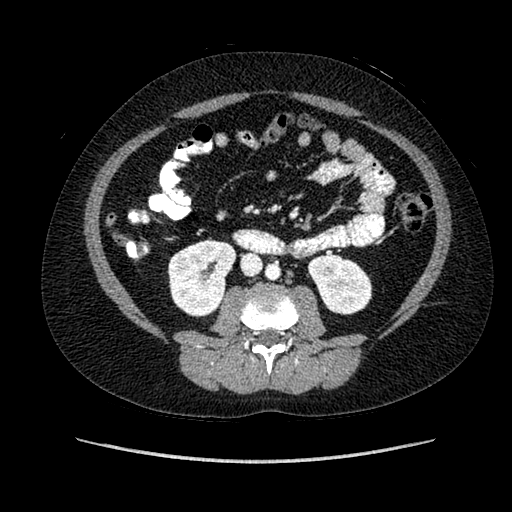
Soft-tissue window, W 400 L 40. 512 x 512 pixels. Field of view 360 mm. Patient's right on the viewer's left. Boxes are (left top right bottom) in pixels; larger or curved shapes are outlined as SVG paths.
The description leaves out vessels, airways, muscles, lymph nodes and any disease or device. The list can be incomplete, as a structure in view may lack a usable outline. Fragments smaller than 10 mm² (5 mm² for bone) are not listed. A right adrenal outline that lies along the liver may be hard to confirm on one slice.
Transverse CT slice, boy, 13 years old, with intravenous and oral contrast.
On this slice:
Large intestine: (104 212 117 225); outline M119 228H124L133 238L146 237L149 241V253L139 260H133L128 257L125 250L113 239L110 234L111 231Z; outline M279 110L305 112L324 120L327 122V126L320 131H314L307 128H299L295 124H291L288 126L287 132L284 135L272 142L264 149H262L258 145L260 137L268 123Z; (394 190 434 233)
Small intestine: outline M204 119L222 128L229 135V139L224 146L214 147L210 152L202 153L182 166L180 187L192 198L191 213L182 220H175L161 211L151 212L147 215L144 225L131 227L126 219V210L142 205L146 197L160 187L159 173L173 146L179 138L188 133L193 124Z; (215 207 227 221); outline M239 129L249 130L255 135L256 145L259 150L258 151L247 148L239 140L236 133Z; (264 164 279 182); outline M327 131H334L343 138H357L395 176V189L385 201L386 227L373 243L328 248L304 259L293 258L287 254L288 243L292 239L308 238L329 230L360 210L357 196L359 178L345 177L324 184L309 179V174L319 166L322 158L331 157L346 165L351 162L348 157H341L323 144L322 134Z; (298 130 312 145)
Right kidney: outline M205 240L227 242L235 251V259L225 276V288L217 308L203 316H192L177 307L172 299L168 266L170 258L175 253L191 244Z
Duodenum: (232 229 286 254)
Spinal canal: (258 327 278 346)
Left kidney: outline M326 254H335L354 262L369 278L371 295L367 304L359 311L337 313L324 304L307 266L315 257Z
Skeleton: (241 298 297 329); outline M290 338L291 344L286 349L281 352H278L274 356L272 360L271 370L269 372L266 367V361L260 353L248 352L244 348V342L247 340L255 346L262 345L267 348H270L276 344H282L286 346Z
Outer skin contour: outline M250 50L317 54L354 64L379 76L418 108L463 169L489 239L493 264L491 306L483 331L470 353L429 388L383 407L354 415L322 417L321 420L285 413H258L232 419L179 417L128 403L102 390L68 361L54 341L42 304V257L56 202L86 145L117 109L159 76L204 56Z